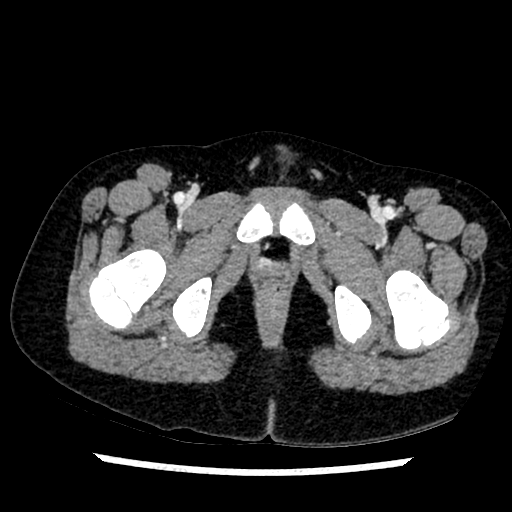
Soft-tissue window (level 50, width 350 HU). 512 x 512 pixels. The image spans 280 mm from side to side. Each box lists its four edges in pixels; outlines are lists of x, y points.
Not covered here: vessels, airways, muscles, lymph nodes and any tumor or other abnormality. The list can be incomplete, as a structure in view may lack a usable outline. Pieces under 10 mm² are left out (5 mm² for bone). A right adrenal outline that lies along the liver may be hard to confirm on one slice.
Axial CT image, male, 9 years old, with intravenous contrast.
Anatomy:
Right proximal femur: outline (139, 249) (151, 249) (159, 253) (165, 261) (166, 272) (160, 285) (138, 308) (133, 321) (127, 327) (120, 329) (108, 324) (96, 313) (90, 301) (89, 288) (101, 269); 12.0 cm²
Left proximal femur: outline (400, 270) (407, 270) (418, 276) (426, 287) (448, 307) (449, 328) (429, 345) (408, 349) (396, 341) (394, 321) (386, 293) (386, 282) (391, 275); 10.7 cm²
Other bones: outline (202, 278) (209, 278) (211, 280) (210, 298) (205, 320) (201, 329) (196, 334) (188, 336) (176, 323) (173, 316) (173, 306) (181, 293); outline (256, 204) (260, 204) (263, 206) (263, 208) (269, 214) (272, 223) (272, 231) (271, 233) (264, 235) (251, 242) (241, 241) (237, 237) (238, 228) (244, 217); outline (294, 203) (297, 204) (311, 223) (315, 237) (314, 240) (309, 244) (299, 244) (280, 232) (279, 223) (282, 215); outline (338, 286) (344, 286) (355, 294) (366, 306) (370, 313) (371, 322) (369, 327) (360, 337) (358, 337) (353, 342) (348, 341) (342, 335) (339, 329) (334, 297) (335, 290)
Skin surface: outline (252, 132) (294, 134) (385, 164) (457, 178) (485, 193) (510, 220) (510, 298) (487, 363) (470, 394) (450, 419) (404, 437) (348, 447) (294, 447) (269, 441) (232, 441) (187, 431) (158, 429) (123, 417) (66, 389) (23, 353) (15, 339) (10, 317) (15, 283) (46, 212) (78, 171) (98, 158) (122, 150) (168, 144) (207, 144)